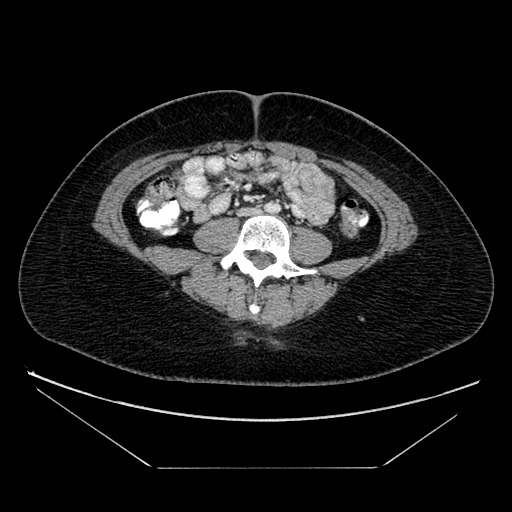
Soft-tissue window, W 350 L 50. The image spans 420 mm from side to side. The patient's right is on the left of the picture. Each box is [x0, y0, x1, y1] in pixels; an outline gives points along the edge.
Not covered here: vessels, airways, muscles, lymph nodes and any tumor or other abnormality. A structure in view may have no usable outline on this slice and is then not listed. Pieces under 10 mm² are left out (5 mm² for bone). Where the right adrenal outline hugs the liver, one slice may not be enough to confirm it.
Transverse CT slice, 13-year-old female, with intravenous and oral contrast.
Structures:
| Label | Position |
|---|---|
| Small intestine | outline 250,150 258,150 265,157 273,155 313,162 330,176 335,185 336,203 328,222 314,226 306,218 297,218 280,177 269,182 252,182 207,171 211,192 204,201 209,202 223,192 229,192 231,199 223,212 195,224 194,212 191,209 185,211 176,194 182,164 195,156 205,158 217,154 224,157 233,152 243,154; 46.0 cm² |
| Large intestine | [135, 168, 181, 236]; [339, 198, 368, 239]; 21.2 cm² |
| Bones | outline 259,215 273,216 283,223 289,237 288,255 290,260 300,268 315,270 314,273 303,273 289,277 283,274 279,277 267,275 257,286 249,273 240,270 236,261 233,261 226,268 223,267 222,260 237,243 246,221 with a hole 258,248 262,251 265,249 270,251 277,258 277,261 262,270 257,269 244,257 242,251; [250, 305, 258, 313] |
| Skin surface | outline 212,90 238,90 251,94 295,92 326,100 376,124 426,164 448,188 473,224 491,263 493,298 487,317 477,332 448,351 384,377 347,385 303,388 157,381 103,365 39,335 22,311 18,273 28,238 56,190 87,152 122,123 165,102 |